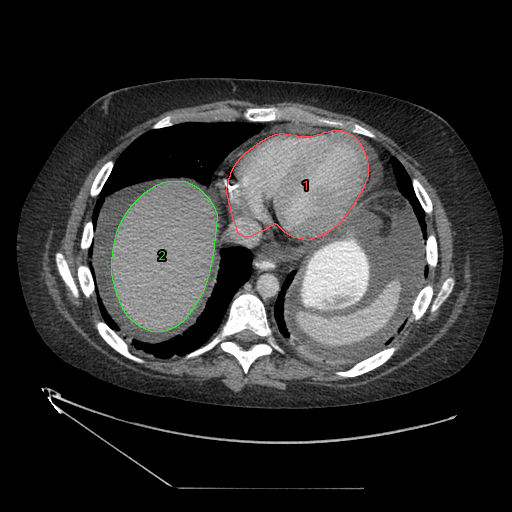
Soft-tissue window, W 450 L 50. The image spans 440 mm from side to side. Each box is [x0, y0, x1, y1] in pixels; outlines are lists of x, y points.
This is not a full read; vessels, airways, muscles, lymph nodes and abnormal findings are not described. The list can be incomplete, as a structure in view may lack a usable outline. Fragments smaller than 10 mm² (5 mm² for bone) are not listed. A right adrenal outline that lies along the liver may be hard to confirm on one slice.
Axial CT, 16 y, boy, IV and oral contrast given.
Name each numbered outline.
1: heart
2: liver
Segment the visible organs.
- Spinal canal: [239, 329, 255, 342]
- Right lung: outline 185,122 244,122 254,124 259,130 220,161 207,184 187,175 171,175 145,179 101,195 116,161 137,138 151,130; [104, 314, 113, 325]; outline 236,247 245,248 251,253 251,272 249,278 238,287 231,297 217,328 198,347 182,355 174,353 170,357 157,357 138,347 136,344 140,342 160,344 182,336 197,322 206,309 206,304 218,282 221,252 225,248
- Left lung: outline 280,295 282,296 281,307 283,311 281,315 285,327 285,332 281,331 278,322 274,316 274,307; outline 393,160 396,160 403,167 403,169 409,177 413,193 423,211 423,219 421,221 419,220 410,200 400,190 398,186 398,179 396,177 392,165
- Heart: outline 331,130 353,135 361,144 368,163 365,184 342,220 328,232 310,239 293,237 274,223 251,236 239,234 226,194 230,172 238,159 274,134 312,136
- Esophagus: [254, 260, 273, 269]
- Liver: outline 166,181 185,181 199,188 217,213 216,231 209,275 198,301 175,327 150,331 132,321 122,309 112,280 111,257 116,231 127,210 144,192
- Spleen: outline 395,277 400,281 400,289 391,316 380,329 361,340 345,345 327,345 305,334 296,324 295,313 300,310 323,317 339,316 357,311 370,304 386,284
- Stomach: outline 346,237 353,237 357,241 368,260 369,276 363,295 357,301 339,309 317,310 308,307 302,300 301,286 309,260 330,242
- Skeleton: outline 57,254 61,254 67,264 69,272 77,290 77,296 75,296 72,293 72,291 60,274 56,261; [78, 266, 93, 296]; [81, 222, 93, 248]; outline 108,162 111,162 112,164 111,170 100,190 96,194 92,195 90,193 92,183 98,172; outline 101,322 112,330 126,344 127,351 131,355 140,359 141,361 131,359 113,348 101,336 98,331 97,325; [154, 116, 170, 127]; outline 217,337 219,337 220,340 211,348 200,354 188,357 189,354 206,346; [221, 293, 270, 337]; outline 223,342 233,342 243,351 248,351 258,344 266,344 271,348 271,351 268,354 258,356 250,364 248,370 245,372 237,358 229,352 224,351 222,349 221,344; [245, 108, 280, 121]; outline 270,338 272,338 273,343 280,350 275,348 271,344 269,341; [319, 119, 341, 125]; outline 389,348 394,349 391,355 382,364 369,371 355,376 342,376 337,373 346,372 359,362 371,357 378,352; [353, 124, 373, 136]; outline 426,286 431,287 432,296 426,310 419,318 416,319 412,310 412,306 419,292; outline 414,180 417,180 419,182 431,200 431,211 427,212 423,208 414,189; [425, 236, 437, 266]; outline 449,278 452,280 453,284 451,287 451,291 436,309 432,311 432,306 438,297 441,287 444,282
- Outer skin contour: outline 177,78 283,80 365,90 426,108 456,132 491,195 503,239 501,276 489,323 476,351 456,373 412,393 361,405 321,409 247,409 192,403 173,397 152,397 121,389 70,365 44,342 26,306 16,260 20,215 34,181 63,134 97,99 121,88